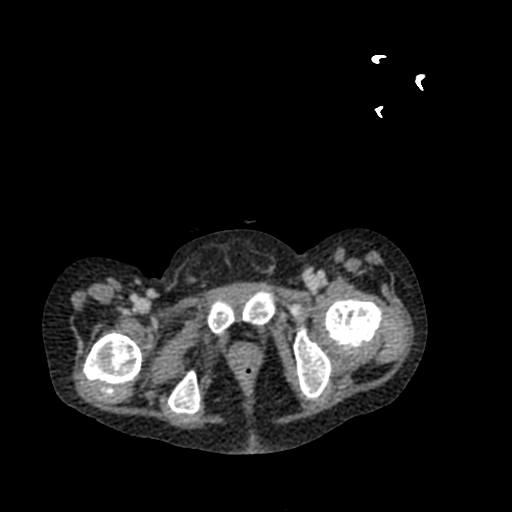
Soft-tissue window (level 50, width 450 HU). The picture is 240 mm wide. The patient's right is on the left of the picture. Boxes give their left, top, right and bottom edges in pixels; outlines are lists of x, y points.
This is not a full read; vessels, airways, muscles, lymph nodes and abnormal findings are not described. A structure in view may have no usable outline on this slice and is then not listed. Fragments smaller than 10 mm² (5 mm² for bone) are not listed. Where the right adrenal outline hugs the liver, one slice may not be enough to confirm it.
CT, axial slice, male aged 4, with intravenous and oral contrast.
Outlined structures:
[{"structure": "rectum", "location": ["left=233, top=364, right=257, bottom=397"], "area": "about 1.2 cm² on this slice"},
{"structure": "prostate", "location": ["left=230, top=343, right=255, bottom=363"]},
{"structure": "right proximal femur", "location": ["left=84, top=334, right=141, bottom=383"], "area": "about 4.8 cm² on this slice"},
{"structure": "left proximal femur", "location": ["left=326, top=299, right=380, bottom=346"], "area": "about 4.6 cm² on this slice"},
{"structure": "other bones", "location": ["left=168, top=371, right=199, bottom=413", "left=208, top=302, right=233, bottom=333", "left=242, top=292, right=274, bottom=324", "left=294, top=329, right=330, bottom=397"]},
{"structure": "outer skin contour", "location": ["outline (232, 227) (254, 228) (298, 248) (312, 245) (342, 230) (359, 228) (376, 232) (397, 246) (417, 278) (427, 321) (423, 353) (402, 391) (382, 407) (350, 419) (307, 443) (262, 454) (215, 453) (129, 435) (103, 425) (68, 405) (52, 383) (42, 335) (45, 303) (61, 273) (85, 258) (109, 258) (154, 273) (161, 270) (192, 238)"]}]